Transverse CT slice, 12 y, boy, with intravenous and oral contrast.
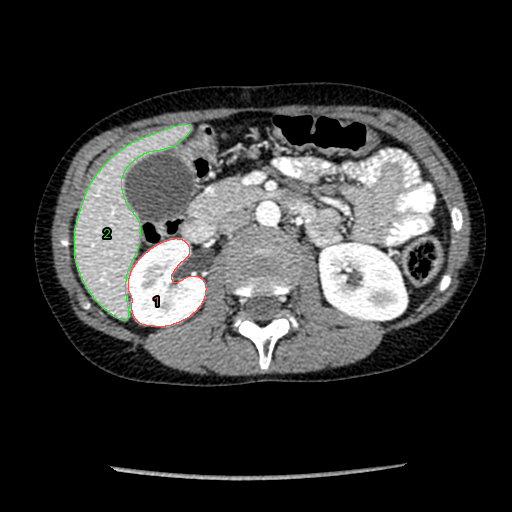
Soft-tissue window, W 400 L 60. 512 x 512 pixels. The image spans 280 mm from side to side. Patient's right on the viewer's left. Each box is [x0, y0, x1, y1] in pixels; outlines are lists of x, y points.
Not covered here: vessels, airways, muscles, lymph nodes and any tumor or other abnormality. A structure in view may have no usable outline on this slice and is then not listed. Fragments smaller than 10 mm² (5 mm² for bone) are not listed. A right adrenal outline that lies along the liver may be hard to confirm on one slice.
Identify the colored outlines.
1: right kidney
2: liver
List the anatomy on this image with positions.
Liver: outline 181,124 191,125 183,139 172,147 139,156 126,168 121,179 125,201 140,226 138,248 125,282 128,317 122,320 93,298 80,276 74,258 74,229 78,213 90,182 114,154 135,140. The gallbladder is at outline 157,152 173,154 186,163 192,175 193,193 179,213 154,220 142,217 131,207 124,193 123,181 126,172 136,161. Right kidney: outline 174,238 182,239 188,244 189,254 174,270 171,278 174,282 187,276 202,278 206,287 204,299 195,312 179,322 165,326 141,324 134,318 131,310 132,299 128,291 130,271 150,248. The large intestine is at outline 179,215 182,216 185,219 185,221 182,227 177,232 169,237 164,237 151,245 146,245 143,242 143,224 147,222 157,223; outline 202,125 209,126 215,134 218,152 213,163 211,174 207,179 199,183 196,181 193,169 178,148 190,139 194,135 197,128; outline 280,113 312,114 339,120 359,120 380,133 384,143 374,151 353,156 349,153 322,152 311,147 296,150 274,140 268,134 273,116; outline 426,234 435,236 442,243 445,251 444,260 440,269 430,281 421,286 415,286 408,279 404,271 401,263 401,251 404,245 410,240. Duodenum: outline 203,215 211,216 216,220 217,228 214,235 206,241 200,243 195,243 186,239 182,235 182,230 186,223 196,217; outline 291,202 308,202 312,204 317,211 316,216 311,220 307,220 302,215 289,213 287,210 287,204. Pancreas: outline 230,177 238,177 243,185 259,187 263,190 263,198 223,213 188,213 191,203 197,197 205,193 216,183. The small intestine is at outline 389,147 404,150 415,161 419,175 432,185 435,204 431,211 431,227 393,246 378,246 355,239 316,246 308,236 306,224 318,217 320,209 330,207 338,212 337,228 346,235 357,225 354,207 336,188 279,172 271,165 273,159 312,157 336,164 343,161 353,163 367,160. Left kidney: outline 346,242 373,246 394,262 407,295 406,306 399,315 389,320 363,319 349,315 329,302 320,279 320,253 329,246. Bones: outline 281,318 284,318 288,321 288,330 275,341 271,350 269,363 267,367 263,369 259,362 260,355 255,343 250,338 243,335 239,331 239,327 235,324 238,320 247,320 255,324 259,328 265,328 274,320; [236, 284, 252, 296]; [274, 286, 288, 294]; [440, 276, 449, 289]; [452, 208, 462, 230]. The skin surface is at outline 292,82 347,83 395,96 414,108 445,139 467,168 483,208 485,252 475,286 451,327 434,347 407,365 334,381 172,385 126,379 91,363 74,347 48,306 34,257 38,207 48,180 64,153 100,119 152,96 202,86.